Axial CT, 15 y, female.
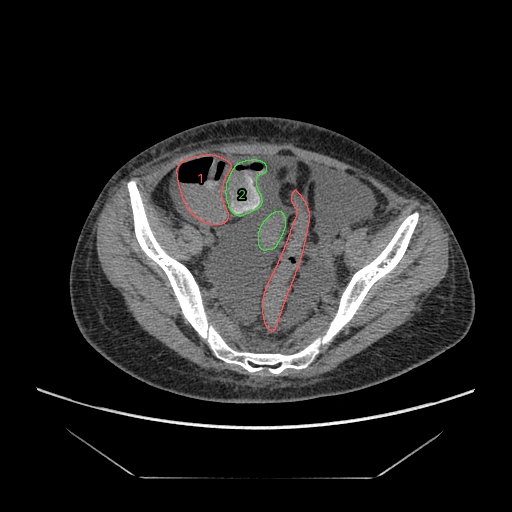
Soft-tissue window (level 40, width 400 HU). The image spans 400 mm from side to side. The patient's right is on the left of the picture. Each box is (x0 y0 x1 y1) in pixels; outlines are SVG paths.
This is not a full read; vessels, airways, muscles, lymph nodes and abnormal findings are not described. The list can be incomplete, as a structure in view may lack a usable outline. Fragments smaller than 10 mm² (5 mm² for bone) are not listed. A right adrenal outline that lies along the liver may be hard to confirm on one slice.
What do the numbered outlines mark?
1: large intestine
2: small intestine
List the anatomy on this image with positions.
Small intestine: (225 159 266 216); (258 211 285 250). Large intestine: outline M206 154L219 156L231 164L221 192L228 218L221 224L206 223L195 217L187 209L178 185L176 169L179 163L187 158Z; outline M294 190L301 195L307 205L309 222L295 275L275 329L271 331L264 323L262 299L266 285L282 253L297 213L291 201V195Z. The skeleton is at outline M131 182L137 188L156 241L167 255L192 275L207 325L240 352L290 356L320 341L336 316L342 295L355 273L384 250L407 217L416 214L417 222L401 259L371 286L351 318L327 341L319 343L311 362L304 367H287L273 373L271 370L282 364L279 361L255 363L248 360L250 366L258 368L249 371L217 355L208 340L184 315L163 269L140 246L135 235L128 188Z. The outer skin contour is at outline M251 116L297 120L341 134L383 159L436 204L461 249L473 288V318L461 339L425 363L365 389L305 401L245 405L201 401L148 385L118 368L86 340L72 312L70 269L84 223L108 181L135 156L175 134L218 120Z.